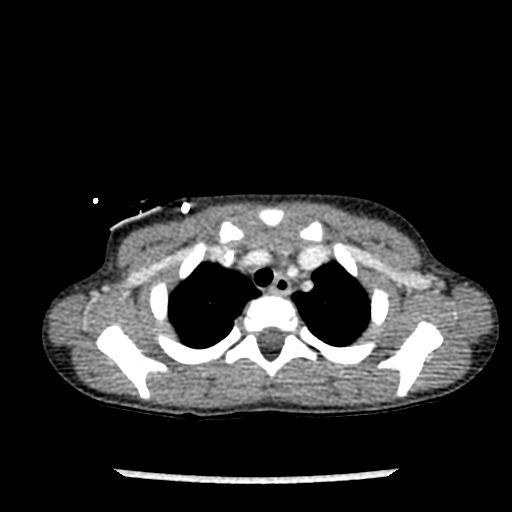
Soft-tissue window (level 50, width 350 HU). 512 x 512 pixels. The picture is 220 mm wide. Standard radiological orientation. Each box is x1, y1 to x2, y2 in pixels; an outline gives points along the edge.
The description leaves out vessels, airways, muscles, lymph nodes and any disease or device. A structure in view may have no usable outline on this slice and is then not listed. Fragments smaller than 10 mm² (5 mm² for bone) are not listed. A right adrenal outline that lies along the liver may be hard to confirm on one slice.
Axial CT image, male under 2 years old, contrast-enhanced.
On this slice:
Right lung at outline [205, 263, 242, 275, 252, 282, 259, 270, 267, 269, 271, 272, 271, 279, 264, 285, 255, 285, 258, 293, 245, 302, 224, 337, 205, 347, 193, 347, 184, 341, 172, 323, 169, 303, 178, 287]. Vertebral canal at x1=260 y1=330 x2=282 y2=351. Esophagus: x1=271 y1=275 x2=290 y2=295. Left lung at outline [332, 263, 340, 266, 357, 283, 365, 294, 369, 306, 369, 316, 365, 326, 350, 341, 342, 345, 332, 345, 317, 337, 308, 327, 293, 299, 296, 293, 310, 292, 315, 285, 314, 273]. Bone at outline [113, 325, 119, 327, 143, 356, 159, 362, 166, 367, 164, 371, 149, 371, 146, 374, 145, 384, 149, 392, 148, 397, 142, 397, 140, 395, 133, 382, 96, 343, 103, 331]; x1=150 y1=283 x2=167 y2=320; outline [234, 327, 238, 329, 240, 334, 239, 337, 219, 356, 199, 363, 182, 363, 176, 360, 164, 350, 158, 339, 160, 335, 162, 335, 188, 348, 195, 350, 204, 350, 216, 345, 223, 340, 229, 335]; x1=179 y1=244 x2=205 y2=277; x1=220 y1=222 x2=241 y2=239; outline [249, 335, 252, 335, 255, 338, 259, 352, 268, 362, 274, 361, 279, 356, 285, 339, 289, 335, 293, 335, 310, 351, 313, 352, 315, 354, 315, 359, 303, 356, 293, 357, 279, 367, 273, 375, 270, 375, 263, 367, 248, 357, 238, 358, 230, 363, 227, 362, 226, 354]; x1=244 y1=296 x2=297 y2=331; x1=260 y1=210 x2=283 y2=225; outline [304, 327, 314, 337, 323, 343, 335, 348, 358, 346, 367, 343, 372, 343, 373, 346, 369, 353, 356, 363, 343, 364, 335, 362, 328, 359, 318, 348, 308, 343, 302, 338, 300, 332]; x1=302 y1=222 x2=322 y2=241; x1=334 y1=244 x2=357 y2=275; x1=371 y1=289 x2=388 y2=324; outline [422, 321, 434, 326, 439, 332, 442, 341, 427, 355, 418, 375, 405, 394, 398, 395, 397, 391, 400, 384, 400, 371, 396, 368, 378, 366, 381, 362, 396, 354]. Body surface (skin) at outline [240, 193, 349, 195, 372, 200, 398, 213, 414, 227, 441, 261, 473, 280, 490, 297, 498, 325, 492, 351, 483, 367, 465, 385, 436, 401, 395, 411, 339, 417, 304, 417, 271, 412, 211, 419, 158, 416, 104, 405, 66, 382, 46, 354, 42, 337, 44, 318, 53, 300, 64, 289, 96, 267, 116, 225, 153, 204, 191, 196].